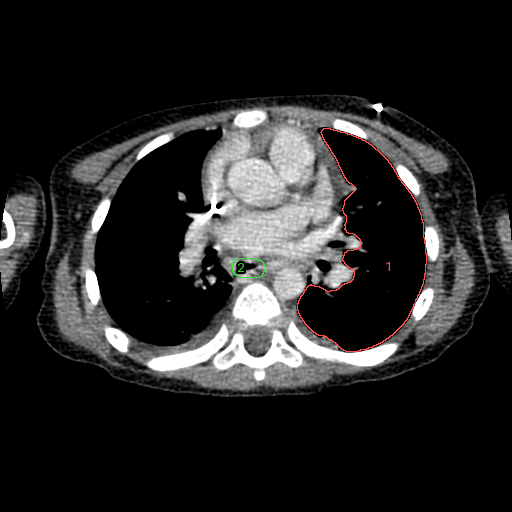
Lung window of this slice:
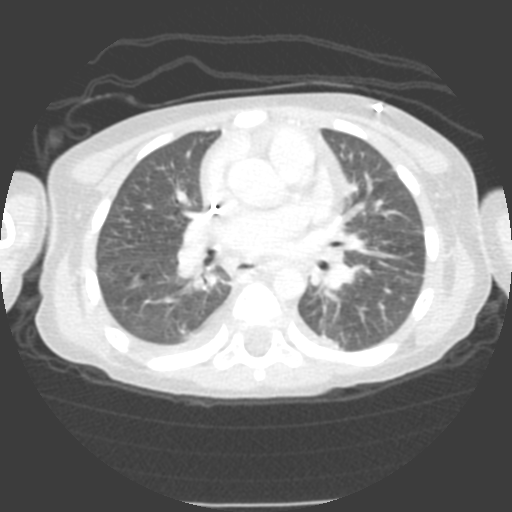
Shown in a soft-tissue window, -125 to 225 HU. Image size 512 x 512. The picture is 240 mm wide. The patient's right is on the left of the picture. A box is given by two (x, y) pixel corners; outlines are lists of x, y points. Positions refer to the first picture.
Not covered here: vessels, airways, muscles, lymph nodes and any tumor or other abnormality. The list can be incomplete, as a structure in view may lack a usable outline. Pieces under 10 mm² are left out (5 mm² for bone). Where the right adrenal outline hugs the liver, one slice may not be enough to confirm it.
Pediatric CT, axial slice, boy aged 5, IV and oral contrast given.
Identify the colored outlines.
1: left lung
2: esophagus
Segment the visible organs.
- Right lung: outline (197, 131) (217, 131) (219, 135) (206, 150) (199, 167) (201, 207) (196, 211) (183, 211) (189, 221) (177, 251) (177, 275) (184, 281) (182, 294) (198, 290) (208, 292) (219, 283) (228, 286) (229, 293) (199, 327) (188, 332) (183, 330) (178, 342) (154, 343) (130, 333) (109, 311) (98, 281) (96, 246) (112, 202) (133, 168) (158, 148) with a hole (178, 188) (190, 201) (188, 207) (177, 199) (175, 191)
- Heart: outline (270, 126) (300, 128) (322, 139) (343, 177) (343, 200) (327, 233) (305, 253) (287, 257) (231, 253) (214, 240) (206, 226) (201, 195) (204, 160) (210, 149) (228, 134)
- Esophagus: (232, 258)-(265, 277)
- Vertebral canal: (245, 328)-(270, 353)
- Left lung: outline (323, 128) (351, 134) (377, 149) (411, 193) (423, 222) (425, 273) (407, 319) (382, 342) (358, 351) (345, 351) (325, 336) (313, 332) (297, 310) (298, 300) (308, 285) (329, 291) (353, 278) (354, 271) (342, 258) (344, 252) (357, 248) (361, 243) (344, 229) (344, 200) (355, 188) (344, 177) (324, 141) (320, 132)
- Bone: (1, 211)-(15, 248); (86, 270)-(99, 304); (92, 200)-(109, 231); (106, 328)-(128, 351); outline (164, 135) (167, 135) (169, 137) (164, 143) (155, 147) (138, 158) (138, 154) (143, 148) (158, 137); outline (222, 326) (225, 326) (227, 330) (227, 338) (223, 344) (207, 359) (192, 365) (172, 370) (157, 370) (148, 365) (148, 363) (154, 358) (188, 352) (200, 348) (211, 341) (219, 332); outline (274, 331) (278, 331) (284, 341) (293, 350) (299, 353) (301, 356) (301, 363) (299, 365) (293, 367) (282, 361) (276, 361) (262, 369) (264, 376) (261, 379) (257, 379) (254, 375) (255, 372) (260, 370) (259, 368) (251, 367) (241, 362) (234, 363) (223, 369) (218, 368) (215, 365) (215, 357) (229, 346) (234, 336) (238, 333) (242, 336) (243, 347) (249, 355) (255, 358) (264, 356) (271, 347); (233, 283)-(280, 325); (235, 110)-(263, 127); outline (292, 322) (298, 331) (311, 342) (318, 346) (338, 352) (362, 352) (386, 344) (394, 344) (396, 347) (385, 359) (373, 365) (355, 365) (345, 361) (340, 361) (335, 358) (327, 359) (324, 357) (315, 357) (303, 352) (291, 340) (288, 333) (288, 328); (334, 120)-(365, 137); (397, 166)-(419, 194); (413, 289)-(433, 319); (425, 228)-(438, 259)
- Body surface (skin): outline (295, 94) (357, 96) (403, 112) (451, 144) (467, 164) (477, 187) (483, 193) (499, 198) (510, 210) (510, 285) (493, 290) (469, 329) (437, 358) (390, 378) (312, 394) (220, 397) (170, 392) (123, 381) (53, 349) (39, 327) (39, 285) (33, 273) (13, 292) (1, 293) (1, 206) (16, 180) (44, 176) (74, 147) (143, 114) (201, 102)